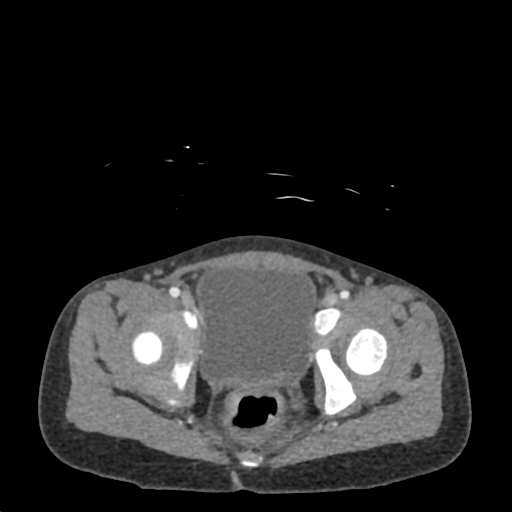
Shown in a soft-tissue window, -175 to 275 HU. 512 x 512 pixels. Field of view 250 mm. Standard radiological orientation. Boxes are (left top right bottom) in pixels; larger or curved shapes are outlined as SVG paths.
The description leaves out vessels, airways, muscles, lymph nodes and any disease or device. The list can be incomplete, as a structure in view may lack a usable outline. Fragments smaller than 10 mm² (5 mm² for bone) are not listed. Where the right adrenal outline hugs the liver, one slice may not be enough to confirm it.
Transverse CT slice, female aged 5, contrast given.
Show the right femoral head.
Outline M143 332H151L155 334L161 342V352L159 357L155 361L148 364L138 361L133 353L134 339Z.
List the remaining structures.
Urinary bladder: outline M226 265L293 268L310 278L315 292L312 348L303 372L245 382L215 381L203 374V321L197 286L208 271Z
Rectum: outline M238 389L273 390L282 398L283 407L279 426L268 438L259 443L246 444L239 441L222 421L221 416L226 398L232 391Z
Uterus and cervix: (244 381 276 388)
Left femoral head: outline M364 329H371L378 332L384 338L386 349V356L380 368L368 374H360L355 372L349 367L347 362V351L351 342L355 336Z
Other bones: (172 362 191 389); (183 312 196 328); outline M329 308L337 310L339 312V316L334 326L325 334H321L316 329V315L320 311Z; outline M320 349H327L329 351L332 361L351 384L352 391L355 395V399L351 403L339 411L331 414L327 413L325 409L326 385L316 359V353Z
Outer skin contour: outline M248 235L288 238L329 250L397 276L426 292L440 305L451 321L461 347L471 403L467 440L451 462L424 475L369 489L291 495L196 493L146 489L93 475L68 465L50 450L40 429L38 392L48 342L68 301L84 286L102 276L214 240Z